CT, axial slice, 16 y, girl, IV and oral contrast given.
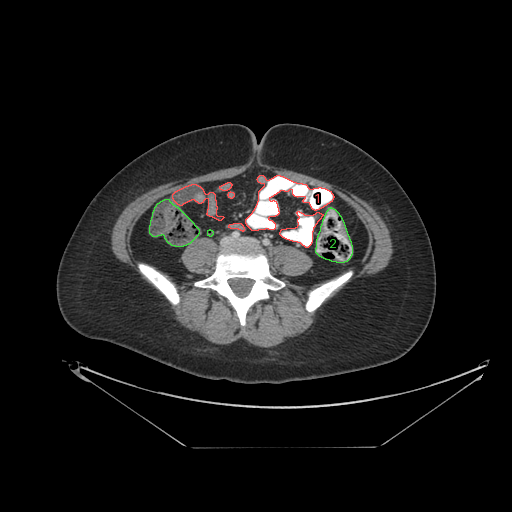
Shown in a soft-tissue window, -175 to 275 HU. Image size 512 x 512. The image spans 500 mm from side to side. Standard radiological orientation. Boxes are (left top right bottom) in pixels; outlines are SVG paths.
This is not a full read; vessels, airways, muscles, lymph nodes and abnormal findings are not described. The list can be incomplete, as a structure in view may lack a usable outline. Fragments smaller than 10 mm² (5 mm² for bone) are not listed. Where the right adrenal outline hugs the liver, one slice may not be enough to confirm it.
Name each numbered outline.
1: small bowel
2: large bowel
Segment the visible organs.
Large bowel at (149 199 199 246); (207 229 213 236); (315 207 352 262). Small bowel at outline M191 184H196L200 186L206 194L209 192H213L215 194L217 206L216 214L218 216L224 217L221 220H218L206 214L208 208L207 198L201 203H198L192 199L182 205L177 204L173 200L172 194L175 191Z; (219 182 232 190); (227 191 234 198); (228 223 244 231); outline M259 175H263L267 180L276 175H280L294 182L306 184L310 189L318 187L325 188L331 191L334 197L332 201L323 207L314 210L308 202L302 201L304 196H294L291 189L288 191L281 190L269 198L271 201H276L279 211L277 215L268 218L275 223V228L251 230L246 225L245 219L254 209L258 200V191L264 185L257 181L256 179Z; outline M297 211L305 215H312L316 212L323 214L313 228L312 242L308 247H305L299 242L286 239L279 234L281 229L294 228L297 226V219L299 217L296 213Z. The bone is at outline M141 264L152 268L162 275L174 287L178 295V301L176 303H173L140 270L139 266Z; outline M220 255H238L253 258L262 255L267 260L270 275L284 284L278 289L269 288L267 290V297L256 300L248 308L243 325L240 323L237 312L231 302L224 295L210 287H201L194 284L205 280L214 273L217 259Z with a hole M231 277H248L255 280L250 293L245 298H238L233 294L227 283V280Z; outline M348 272H350L351 275L342 284L332 290L316 308L312 311H309L306 308V304L311 292L324 284L335 281L339 277Z. Body surface (skin): outline M219 124H239L257 136L278 124L318 128L366 152L398 182L423 222L435 264L433 310L425 330L405 354L376 367L317 379L237 383L186 373L119 345L86 337L66 322L56 296L58 267L66 245L92 199L115 174L154 146L186 132Z.